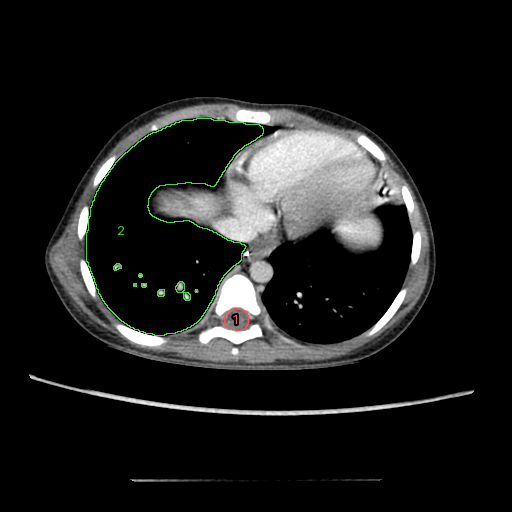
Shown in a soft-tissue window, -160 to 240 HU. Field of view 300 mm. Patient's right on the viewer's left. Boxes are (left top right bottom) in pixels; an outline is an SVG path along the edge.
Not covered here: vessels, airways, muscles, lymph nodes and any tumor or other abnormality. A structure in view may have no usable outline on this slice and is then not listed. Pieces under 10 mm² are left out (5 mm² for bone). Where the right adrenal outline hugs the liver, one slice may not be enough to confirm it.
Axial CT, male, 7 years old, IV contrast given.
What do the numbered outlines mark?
1: spinal canal
2: right lung
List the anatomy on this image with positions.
Right lung: outline M196 118L259 124L263 133L233 156L214 186L186 182L157 187L148 199L149 212L167 222L189 220L246 246L241 260L223 276L207 309L196 323L175 333L154 335L121 321L98 293L86 261L90 207L105 176L132 146L152 132L181 120Z
Liver: outline M171 193H204L219 197L224 202V211L221 215L208 219H199L187 215L167 213L161 206V200L165 195Z; outline M360 214H370L379 224L380 235L379 240L375 245L352 243L345 241L335 229L336 223L340 219L347 216Z
Heart: outline M288 129L322 130L351 140L374 165L377 171L375 179L349 206L295 237L269 234L238 241L223 235L212 223L232 212L227 172L233 159L250 144Z
Spinal canal: outline M234 308L242 309L248 315V324L244 329L235 330L227 327L224 324L225 314L229 310Z
Esophagus: (242 247 263 263)
Left lung: outline M387 206H404L411 230V251L401 286L383 314L357 335L333 343L305 341L282 329L262 300V294L274 275L270 255L284 244L305 245L324 239L333 241L355 257L375 252L385 239L380 211Z
Bones: (78 208 87 237); (81 261 94 295); (94 157 114 184); outline M119 325L125 326L142 334L161 338L163 341L160 344L153 346L139 344L126 337L118 329L117 327Z; outline M253 325H257L259 327L261 335L244 340L239 343H234L224 337L219 336L212 337L205 343H203L200 340V336L202 333L217 326L227 330L245 331Z; outline M235 275L245 278L252 285L255 293L256 303L260 310L257 314H253L246 309L238 306L231 307L220 315L216 312V306L221 293L222 286L229 278Z; outline M240 110L265 112L269 115L270 118L268 121L264 123L256 121L239 120L236 117V114Z; (358 136 384 159); outline M403 290L405 291L404 297L395 312L377 331L371 334L370 332L389 309L398 294Z; (401 186 414 211); (412 232 421 263)
Skin surface: outline M204 96L262 104H300L329 110L365 126L383 140L401 161L429 217L435 268L431 287L421 308L409 325L383 349L354 363L311 369L197 367L157 361L110 347L87 332L69 313L50 280L45 255L50 238L78 184L107 142L132 119L168 102Z